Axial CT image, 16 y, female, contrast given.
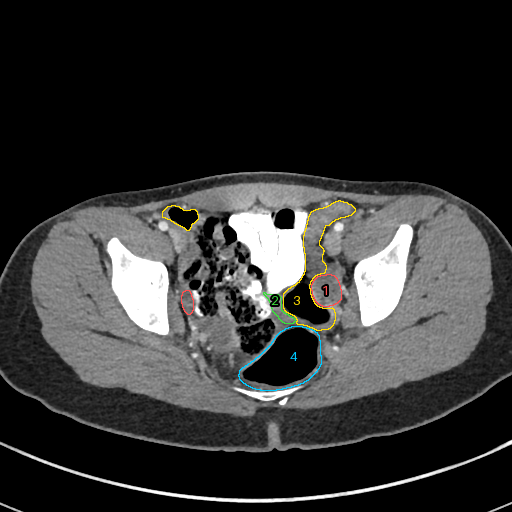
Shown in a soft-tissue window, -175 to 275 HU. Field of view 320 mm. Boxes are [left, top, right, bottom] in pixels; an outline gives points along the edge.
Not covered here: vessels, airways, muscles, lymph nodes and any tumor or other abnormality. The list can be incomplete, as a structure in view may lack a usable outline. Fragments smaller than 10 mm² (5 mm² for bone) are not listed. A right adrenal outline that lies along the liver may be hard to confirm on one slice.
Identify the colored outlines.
1: gonads (ovaries)
2: uterus and cervix
3: large intestine
4: rectum
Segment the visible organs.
- Small intestine: outline 254,205 269,209 303,207 307,210 307,217 301,235 303,271 299,279 281,294 261,292 277,326 269,343 256,356 245,359 234,352 221,354 212,348 208,335 194,317 192,291 180,285 177,262 188,246 190,230 199,220 200,212 234,214
- Large intestine: [162, 205, 198, 230]; outline 338,200 351,204 355,211 351,215 341,217 326,225 319,241 324,250 322,260 326,269 324,273 316,275 310,282 310,293 318,306 334,309 335,320 330,328 316,330 306,325 297,324 296,318 284,310 283,293 298,282 304,273 303,235 310,212
- Rectum: outline 291,326 306,327 319,335 321,364 317,371 303,383 276,390 255,389 243,383 238,376 239,370 257,357 280,331
- Uterus and cervix: outline 263,292 267,294 278,294 281,297 281,309 285,313 293,317 295,321 293,323 282,322 272,311 270,303 263,294
- Gonads (ovaries): [181, 290, 193, 314]; [311, 274, 341, 306]
- Skeleton: outline 113,237 116,237 134,255 159,261 164,265 168,275 166,302 168,332 166,334 140,327 129,317 114,292 111,283 112,259 107,250 108,242; outline 236,388 256,392 275,392 288,390 292,388 296,389 290,393 281,395 274,399 263,400 248,395 239,391; outline 402,224 411,227 412,237 406,259 406,276 401,295 396,306 387,316 366,326 361,322 354,270 361,260 384,249
- Outer skin contour: outline 235,172 291,172 342,180 419,182 441,188 477,208 511,244 510,377 463,407 415,429 350,445 263,453 182,449 121,437 59,415 1,379 1,267 32,229 63,210 97,196